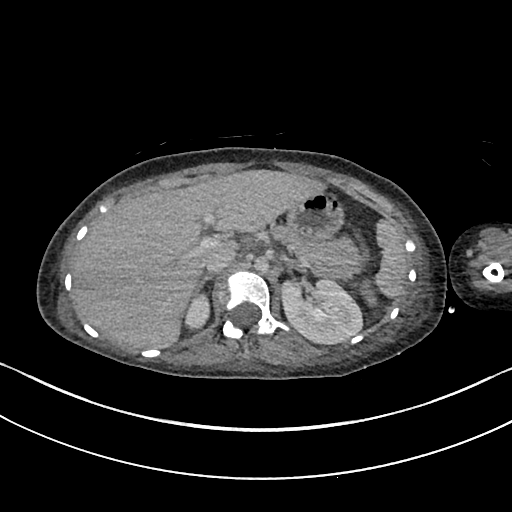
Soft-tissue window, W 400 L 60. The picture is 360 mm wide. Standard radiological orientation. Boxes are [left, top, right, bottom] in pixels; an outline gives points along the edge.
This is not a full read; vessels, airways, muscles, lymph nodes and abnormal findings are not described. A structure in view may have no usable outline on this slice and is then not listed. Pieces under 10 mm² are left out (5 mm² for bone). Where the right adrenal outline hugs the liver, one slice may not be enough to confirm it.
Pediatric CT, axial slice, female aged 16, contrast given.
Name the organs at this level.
Liver, right kidney, right adrenal gland, spinal canal, pancreas, left kidney, left adrenal gland, stomach, large intestine and spleen.
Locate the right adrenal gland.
At [191, 279, 205, 297]; [206, 285, 210, 296].
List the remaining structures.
- Liver: outline 252,170 297,174 321,182 326,187 298,201 264,227 235,233 232,238 238,250 232,256 220,253 209,256 189,294 180,332 174,342 163,347 131,350 107,338 80,318 71,295 73,257 98,219 133,200
- Right kidney: [185, 294, 209, 330]
- Spinal canal: [232, 303, 260, 327]
- Pancreas: outline 282,225 287,226 302,239 311,243 327,242 341,237 350,239 359,253 361,269 355,275 346,279 315,275 298,259 295,251 289,245 278,241 274,237 272,230
- Left kidney: outline 323,279 330,279 337,283 355,301 362,316 360,330 352,337 336,344 316,343 304,337 288,320 282,302 281,288 289,280 297,285 302,299 308,305 314,308 324,306 325,303 315,290 316,283
- Left adrenal gland: [285, 260, 291, 266]
- Stomach: [287, 192, 343, 242]
- Large intestine: outline 355,227 359,228 362,231 371,250 371,276 379,296 379,304 375,308 372,308 365,303 360,292 359,278 363,269 363,258 353,231
- Spleen: [375, 219, 406, 296]
- Bones: [65, 274, 71, 289]; [77, 226, 87, 239]; [84, 324, 97, 337]; [101, 208, 104, 211]; [142, 349, 159, 357]; [223, 321, 242, 338]; outline 237,272 252,273 263,280 269,295 269,312 277,322 286,326 288,328 287,329 277,326 270,333 259,333 258,330 260,327 258,322 261,319 262,311 257,304 248,299 242,300 231,308 227,307 227,304 231,299 228,279; [352, 336, 361, 343]; [390, 308, 397, 318]; [406, 241, 414, 251]; [409, 270, 415, 280]; [482, 262, 504, 282]
- Skin surface: outline 222,146 331,154 386,178 400,187 426,216 438,236 446,260 456,240 469,228 483,222 509,222 510,311 485,311 468,305 459,299 448,275 444,293 447,304 435,327 424,338 390,359 342,377 176,377 115,361 80,347 57,333 40,312 36,288 46,248 69,214 98,186 134,164 167,154